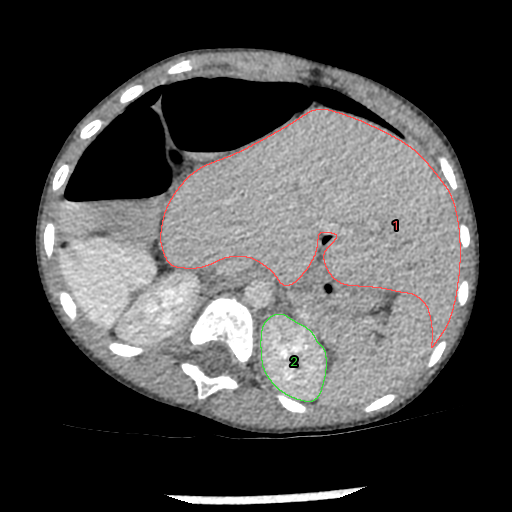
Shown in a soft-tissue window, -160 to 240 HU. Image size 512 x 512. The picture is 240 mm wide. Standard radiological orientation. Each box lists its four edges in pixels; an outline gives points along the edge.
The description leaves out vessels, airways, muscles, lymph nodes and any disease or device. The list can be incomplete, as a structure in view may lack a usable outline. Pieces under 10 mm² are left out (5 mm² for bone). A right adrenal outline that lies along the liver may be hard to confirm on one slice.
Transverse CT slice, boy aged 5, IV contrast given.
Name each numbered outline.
1: liver
2: left kidney
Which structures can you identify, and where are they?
| Label | Position |
|---|---|
| Spinal canal | left=198, top=343, right=232, bottom=375 |
| Liver | outline (315, 109) (345, 114) (401, 140) (428, 163) (451, 195) (459, 228) (459, 275) (449, 321) (432, 347) (430, 316) (418, 297) (380, 287) (347, 285) (331, 276) (323, 254) (336, 237) (333, 233) (321, 232) (318, 235) (315, 255) (309, 266) (289, 285) (280, 283) (268, 268) (250, 257) (230, 256) (202, 267) (184, 268) (171, 265) (164, 256) (160, 242) (164, 212) (175, 191) (190, 174) (250, 146) |
| Spleen | outline (401, 294) (418, 299) (428, 317) (430, 339) (422, 363) (401, 384) (375, 398) (344, 406) (322, 405) (319, 399) (336, 355) (341, 352) (373, 355) (382, 341) (392, 304) |
| Stomach | left=311, top=277, right=382, bottom=312 |
| Pancreas | outline (301, 292) (311, 294) (331, 310) (357, 316) (371, 325) (379, 338) (375, 351) (371, 354) (364, 354) (339, 351) (329, 347) (319, 335) (311, 319) (294, 305) (294, 296) |
| Large intestine | outline (190, 75) (296, 80) (310, 88) (313, 102) (303, 112) (259, 139) (223, 155) (188, 161) (178, 170) (163, 199) (157, 236) (150, 250) (155, 274) (131, 298) (110, 328) (102, 329) (81, 309) (60, 267) (60, 205) (67, 178) (89, 141) (124, 105) (160, 82) |
| Right adrenal gland | left=201, top=275, right=212, bottom=294 |
| Left adrenal gland | left=275, top=302, right=294, bottom=314 |
| Right kidney | outline (182, 271) (194, 274) (200, 282) (200, 290) (193, 308) (183, 324) (169, 337) (152, 344) (136, 344) (120, 339) (116, 335) (116, 326) (131, 304) (158, 280) |
| Left kidney | outline (274, 314) (284, 314) (305, 326) (325, 351) (326, 369) (323, 384) (319, 395) (312, 401) (296, 399) (285, 394) (271, 382) (264, 371) (260, 347) (261, 330) (264, 322) |
| Skeleton | left=43, top=223, right=54, bottom=255; left=53, top=165, right=68, bottom=189; left=60, top=292, right=76, bottom=318; left=80, top=120, right=101, bottom=138; left=109, top=343, right=141, bottom=356; left=120, top=85, right=142, bottom=102; left=168, top=61, right=191, bottom=73; outline (185, 363) (196, 366) (208, 378) (227, 376) (232, 379) (237, 384) (237, 386) (234, 388) (223, 387) (210, 393) (205, 397) (200, 398) (198, 396) (198, 386) (195, 380) (182, 369) (182, 364); outline (219, 298) (234, 299) (249, 312) (252, 321) (252, 348) (251, 354) (245, 361) (240, 361) (236, 357) (226, 341) (210, 339) (200, 344) (194, 344) (190, 339) (194, 326) (206, 308); left=278, top=395, right=305, bottom=412; left=365, top=394, right=394, bottom=411; left=428, top=342, right=445, bottom=366; left=440, top=158, right=456, bottom=189; left=457, top=281, right=468, bottom=304; left=460, top=225, right=469, bottom=247 |
| Outer skin contour | outline (212, 48) (284, 52) (375, 81) (408, 100) (430, 118) (457, 157) (477, 226) (479, 266) (473, 306) (459, 343) (439, 373) (407, 405) (383, 419) (346, 429) (306, 433) (257, 433) (229, 427) (152, 399) (111, 377) (75, 345) (48, 303) (36, 260) (36, 223) (46, 181) (68, 137) (95, 106) (140, 72) (172, 56) |